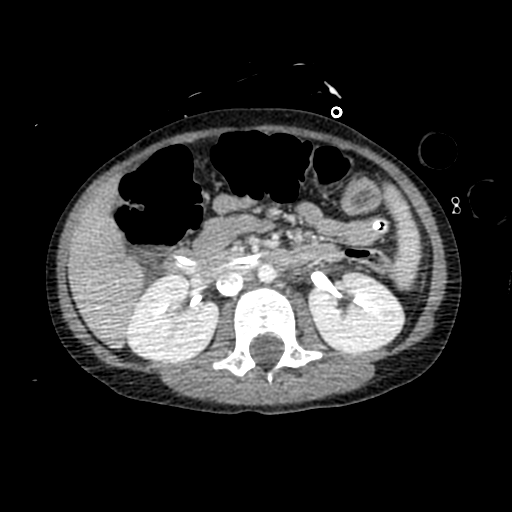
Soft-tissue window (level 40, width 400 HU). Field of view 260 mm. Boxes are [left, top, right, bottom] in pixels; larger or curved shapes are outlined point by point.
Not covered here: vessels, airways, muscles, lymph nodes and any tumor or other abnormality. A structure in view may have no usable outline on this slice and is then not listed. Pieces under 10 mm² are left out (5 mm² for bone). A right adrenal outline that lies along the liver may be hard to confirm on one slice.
CT, axial slice, female aged 5, contrast-enhanced.
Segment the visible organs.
[{"structure": "liver", "location": ["outline 109,180 112,180 112,185 106,205 107,220 127,254 139,264 142,274 141,287 128,314 121,345 117,348 107,344 84,318 68,273 70,245 80,216 91,198"]},
{"structure": "large intestine", "location": ["outline 229,129 283,131 341,148 360,171 379,185 377,207 369,213 347,214 331,193 316,189 307,192 299,203 289,206 216,192 209,200 203,223 187,243 166,254 128,245 109,215 111,193 118,176 136,159 156,147 195,141", "[343, 245, 391, 273]"]},
{"structure": "right kidney", "location": ["outline 169,274 179,274 186,279 185,307 188,310 206,301 213,302 218,308 217,321 208,344 196,355 178,361 148,359 129,347 127,329 145,290 154,281"]},
{"structure": "duodenum", "location": ["[171, 253, 197, 274]", "[224, 250, 302, 269]"]},
{"structure": "small intestine", "location": ["outline 237,213 260,216 269,221 273,225 273,229 265,234 247,234 231,241 231,245 241,244 244,247 244,251 234,253 223,260 214,275 204,275 202,273 203,263 194,250 192,243 198,237 208,219 214,216", "[213, 195, 252, 212]", "outline 303,202 309,202 316,205 323,216 329,220 358,221 369,216 382,215 390,218 393,222 389,232 378,240 368,242 340,240 326,234 296,214 296,210", "[304, 243, 341, 263]"]},
{"structure": "left kidney", "location": ["outline 350,272 366,274 386,288 397,299 404,313 403,326 395,337 380,347 360,353 333,349 318,332 308,303 313,288 323,288 334,298 341,299 344,294 335,282"]},
{"structure": "spleen", "location": ["outline 387,183 394,185 405,197 419,232 421,248 420,263 415,279 408,288 400,287 392,277 397,252 398,234 395,217 385,199 385,185"]},
{"structure": "bones", "location": ["outline 262,288 270,289 287,300 293,314 297,344 304,350 320,352 321,357 296,367 277,367 285,347 283,340 272,331 258,333 251,339 248,349 254,365 243,375 237,375 223,367 215,369 213,364 227,358 235,349 234,318 239,300 244,294"]},
{"structure": "skin surface", "location": ["outline 226,108 289,108 336,118 404,162 439,201 457,245 461,291 445,346 419,376 386,393 348,405 292,413 208,413 140,401 117,393 83,369 66,350 54,328 46,296 48,247 66,205 91,174 135,142 187,116"]}]